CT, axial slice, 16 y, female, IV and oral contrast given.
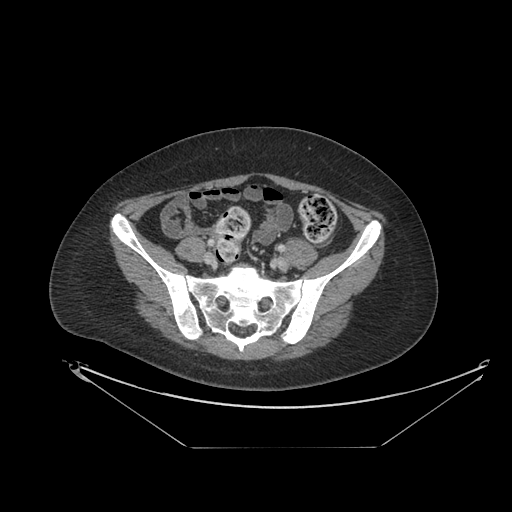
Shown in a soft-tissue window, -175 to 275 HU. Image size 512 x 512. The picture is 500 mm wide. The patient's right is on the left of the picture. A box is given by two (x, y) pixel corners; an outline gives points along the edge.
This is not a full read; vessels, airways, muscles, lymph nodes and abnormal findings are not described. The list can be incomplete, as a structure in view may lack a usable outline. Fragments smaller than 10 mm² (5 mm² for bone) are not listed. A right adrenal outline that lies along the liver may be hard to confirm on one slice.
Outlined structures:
Small bowel: outline (256, 183) (276, 188) (283, 194) (283, 202) (293, 210) (294, 217) (289, 230) (270, 243) (266, 245) (258, 241) (251, 243) (250, 238) (255, 229) (264, 227) (268, 210) (277, 204) (267, 203) (263, 199) (252, 201) (242, 192) (237, 202) (224, 197) (206, 199) (206, 206) (202, 210) (190, 201) (188, 203) (191, 224) (194, 227) (212, 226) (211, 235) (191, 234) (174, 240) (163, 234) (159, 213) (174, 196) (190, 190) (228, 186) (236, 186) (242, 192) (248, 184)
Large bowel: outline (233, 206) (239, 206) (247, 212) (250, 218) (250, 227) (241, 241) (239, 257) (233, 263) (224, 266) (221, 265) (214, 256) (214, 229) (220, 215) (225, 210); outline (310, 193) (318, 193) (325, 196) (332, 203) (337, 212) (337, 220) (333, 232) (325, 241) (318, 244) (310, 243) (304, 237) (302, 233) (301, 220) (298, 213) (299, 203) (307, 194)
Bone: outline (116, 214) (127, 221) (144, 251) (160, 267) (184, 278) (200, 279) (227, 277) (235, 267) (253, 268) (260, 279) (273, 282) (315, 279) (332, 272) (349, 257) (366, 226) (373, 220) (379, 223) (380, 228) (376, 240) (366, 252) (332, 276) (323, 287) (311, 322) (301, 339) (295, 343) (283, 339) (297, 307) (295, 304) (281, 318) (275, 332) (260, 336) (240, 350) (222, 333) (207, 330) (200, 303) (189, 290) (189, 299) (201, 331) (194, 339) (182, 333) (167, 286) (155, 268) (114, 232) (111, 222) with a hole (222, 294) (230, 300) (225, 311) (220, 310) (215, 302) (215, 298) with a hole (267, 295) (272, 299) (272, 307) (261, 313) (257, 307) with a hole (231, 323) (243, 327) (255, 323) (258, 327) (252, 335) (240, 338) (227, 329)
Body surface (skin): outline (244, 126) (296, 128) (334, 140) (373, 163) (411, 201) (431, 247) (437, 275) (437, 304) (423, 336) (402, 355) (368, 371) (311, 387) (284, 391) (238, 391) (177, 377) (100, 341) (70, 333) (56, 320) (48, 294) (52, 264) (67, 229) (88, 199) (117, 172) (164, 146) (203, 132)